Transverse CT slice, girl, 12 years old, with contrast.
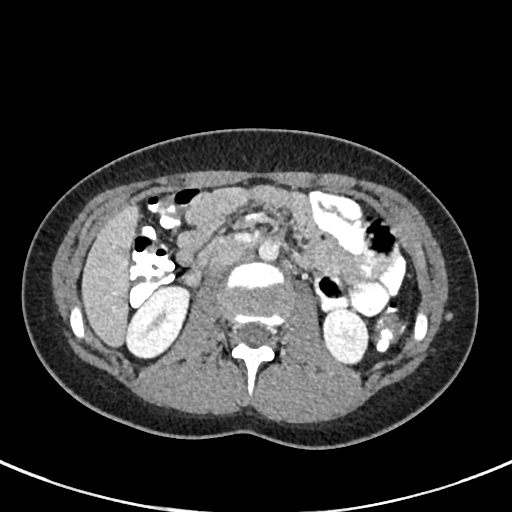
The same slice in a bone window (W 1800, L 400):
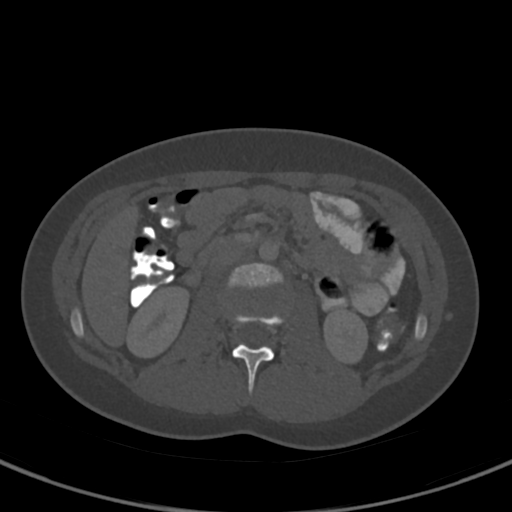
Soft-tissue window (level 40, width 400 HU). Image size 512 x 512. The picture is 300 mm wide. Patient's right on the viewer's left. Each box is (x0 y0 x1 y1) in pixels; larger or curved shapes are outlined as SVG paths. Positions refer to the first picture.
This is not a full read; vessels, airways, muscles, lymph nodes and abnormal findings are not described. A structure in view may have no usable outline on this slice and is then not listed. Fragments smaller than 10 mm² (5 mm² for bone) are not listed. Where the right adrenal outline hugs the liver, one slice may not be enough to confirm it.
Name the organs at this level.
Liver, right kidney, large intestine, small intestine, duodenum and left kidney.
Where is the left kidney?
At (323 309 367 363).
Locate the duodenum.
Outline M220 234H229L246 243L252 242L263 234L279 236L283 238L307 263L309 270L308 271L299 266L289 256L282 245L265 239L250 249L227 250L216 253L207 263L198 286L191 287L185 285L182 281V277L193 265L198 253L210 240Z.
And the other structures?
- Liver: outline M128 206L137 207V223L129 248L127 321L123 343L118 347H111L99 337L88 320L82 297V276L95 238L108 221Z
- Right kidney: outline M167 286L184 288L189 295L179 332L160 354L149 358L138 357L126 345V333L130 321L140 306L153 293Z
- Large intestine: outline M189 187L200 188L201 191L186 207L179 229L174 235L173 255L177 277L172 283L155 289L132 310L129 303L130 252L143 202L151 195Z; (370 300 409 352)
- Small intestine: outline M260 183L303 194L312 190L339 194L381 217L394 232L405 260V271L397 293L372 316L346 307H334L324 312L313 286L310 265L300 253L294 218L286 211L259 203L239 209L201 246L189 265L181 266L176 260V238L187 226L184 217L193 200L202 192L216 188L252 187Z
- Skeleton: (70 308 83 336); (228 263 283 288); outline M240 343H243L252 349H257L265 345L271 348L274 354L272 359L267 361L263 360L259 363L255 372L253 387L250 393L248 390V369L246 363L242 358H236L232 355V350Z; outline M238 315L254 317H271L276 315L283 321L278 324L270 326L259 320L242 323L235 319Z; (415 315 426 339)
- Outer skin contour: outline M229 128L302 130L335 136L371 148L412 173L442 203L459 227L477 278L478 311L473 342L451 383L422 411L394 429L360 443L331 449L289 447L247 434L204 439L165 437L130 427L85 406L52 377L37 356L22 313V276L32 239L50 209L87 175L125 154L171 138Z